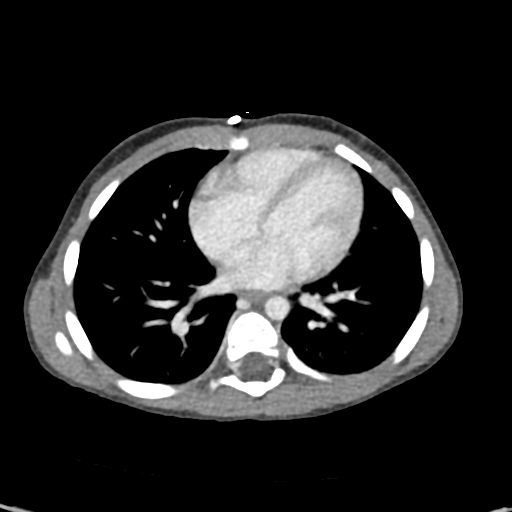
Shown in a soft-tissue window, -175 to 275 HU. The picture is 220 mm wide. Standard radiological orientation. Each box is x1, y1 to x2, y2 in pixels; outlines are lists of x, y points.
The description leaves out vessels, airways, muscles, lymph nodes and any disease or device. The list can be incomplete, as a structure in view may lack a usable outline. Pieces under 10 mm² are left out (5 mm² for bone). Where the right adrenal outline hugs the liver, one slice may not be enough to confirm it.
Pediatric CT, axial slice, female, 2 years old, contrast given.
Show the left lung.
Outline [363, 174, 369, 175, 381, 187, 389, 193, 391, 197, 395, 201, 395, 203, 404, 214, 411, 227, 411, 229, 413, 231, 413, 233, 415, 235, 415, 239, 417, 241, 417, 246, 419, 249, 419, 268, 421, 271, 421, 291, 419, 295, 419, 302, 417, 305, 417, 309, 413, 316, 413, 318, 411, 320, 411, 322, 409, 324, 409, 326, 405, 330, 405, 332, 401, 336, 401, 338, 397, 343, 384, 357, 373, 365, 363, 369, 358, 369, 357, 370, 356, 369, 345, 369, 344, 368, 340, 369, 337, 367, 330, 369, 322, 364, 322, 362, 325, 360, 325, 358, 322, 354, 322, 351, 320, 349, 317, 352, 317, 357, 319, 359, 317, 361, 310, 360, 308, 358, 304, 359, 302, 358, 294, 350, 293, 346, 282, 335, 282, 327, 284, 323, 292, 315, 295, 310, 299, 308, 302, 308, 309, 311, 311, 314, 305, 320, 305, 328, 310, 332, 313, 332, 315, 330, 324, 330, 328, 327, 331, 327, 342, 334, 351, 334, 353, 333, 360, 336, 365, 336, 366, 337, 368, 336, 368, 334, 364, 331, 353, 329, 344, 320, 335, 308, 336, 306, 344, 302, 349, 304, 355, 304, 365, 308, 372, 306, 374, 304, 373, 301, 363, 297, 360, 297, 358, 295, 358, 293, 362, 289, 364, 285, 362, 282, 360, 282, 352, 287, 343, 287, 337, 279, 333, 278, 328, 283, 329, 290, 326, 293, 323, 293, 318, 289, 314, 288, 320, 282, 332, 279, 335, 275, 339, 273, 346, 266, 353, 257, 354, 253, 358, 247, 360, 239, 364, 235, 366, 231, 364, 227, 364, 224, 367, 217, 368, 200, 366, 193, 366, 187, 364, 185, 364, 180, 362, 176].
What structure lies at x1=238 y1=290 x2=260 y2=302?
Esophagus.
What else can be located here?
- Spinal canal: x1=238 y1=353 x2=271 y2=381
- Right lung: outline [190, 148, 225, 153, 196, 183, 186, 215, 191, 238, 214, 273, 207, 282, 194, 285, 183, 303, 181, 299, 147, 297, 143, 302, 147, 306, 177, 309, 168, 319, 151, 319, 143, 325, 166, 326, 184, 345, 190, 328, 204, 321, 202, 316, 192, 320, 188, 318, 198, 302, 233, 296, 233, 309, 213, 357, 201, 372, 183, 380, 135, 379, 109, 365, 95, 350, 82, 326, 74, 298, 80, 248, 94, 220, 129, 177, 162, 156]
- Heart: outline [265, 146, 317, 150, 349, 164, 361, 183, 361, 216, 349, 247, 323, 273, 289, 287, 238, 287, 218, 270, 198, 245, 189, 223, 189, 207, 196, 189, 213, 167, 230, 156]
- Nipple region of the left breast: x1=357 y1=133 x2=366 y2=144
- Skeleton: x1=55 y1=332 x2=71 y2=354; x1=63 y1=241 x2=79 y2=284; outline [69, 311, 75, 316, 79, 322, 89, 342, 91, 347, 91, 358, 87, 357, 79, 350, 69, 332, 65, 317, 66, 313]; outline [115, 180, 117, 180, 118, 182, 115, 189, 98, 212, 92, 218, 90, 218, 89, 211, 92, 204, 100, 193]; x1=118 y1=380 x2=175 y2=398; outline [276, 368, 279, 368, 284, 372, 281, 381, 277, 385, 258, 396, 253, 396, 230, 385, 218, 382, 221, 378, 231, 375, 234, 375, 242, 382, 267, 382, 271, 379, 272, 374]; x1=227 y1=312 x2=278 y2=361; x1=232 y1=139 x2=246 y2=148; outline [289, 349, 301, 363, 326, 378, 319, 379, 311, 375, 297, 371, 288, 360, 287, 353]; x1=335 y1=144 x2=371 y2=171; x1=392 y1=188 x2=413 y2=217; outline [425, 307, 428, 309, 427, 318, 424, 328, 418, 340, 402, 359, 395, 362, 394, 354, 396, 349, 418, 314]; x1=420 y1=239 x2=434 y2=285
- Outer skin contour: outline [280, 113, 322, 116, 353, 128, 383, 149, 413, 182, 450, 250, 461, 283, 461, 320, 444, 354, 418, 375, 355, 405, 322, 415, 286, 420, 216, 421, 151, 413, 73, 386, 49, 372, 29, 343, 24, 324, 24, 299, 33, 272, 72, 197, 94, 166, 128, 137, 169, 120]